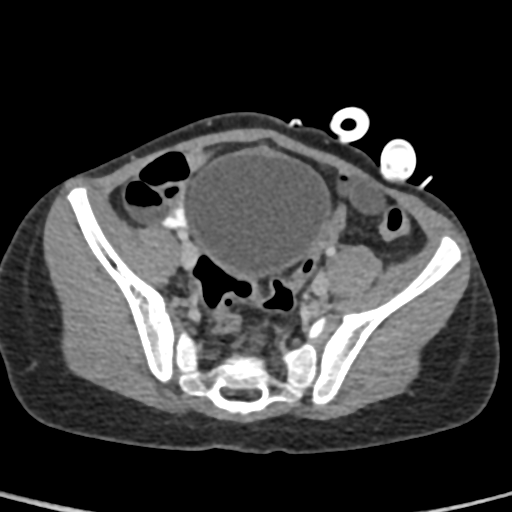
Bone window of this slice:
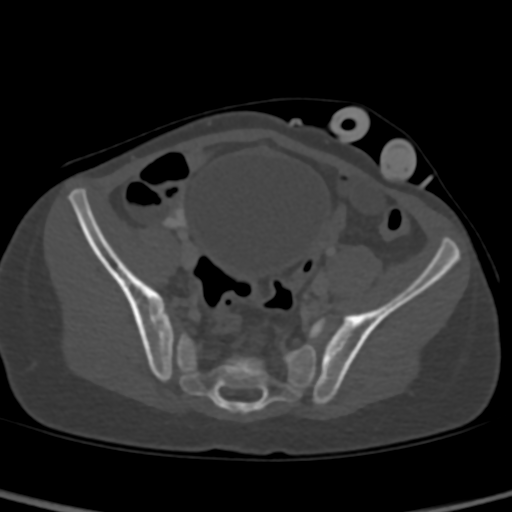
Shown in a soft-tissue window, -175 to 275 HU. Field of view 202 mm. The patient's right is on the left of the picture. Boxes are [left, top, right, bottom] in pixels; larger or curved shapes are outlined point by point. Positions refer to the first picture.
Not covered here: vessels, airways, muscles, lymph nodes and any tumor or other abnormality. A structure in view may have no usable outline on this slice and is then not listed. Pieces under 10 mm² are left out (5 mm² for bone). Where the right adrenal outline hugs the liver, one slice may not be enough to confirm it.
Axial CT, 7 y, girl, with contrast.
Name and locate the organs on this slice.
- Small intestine: outline 171,150 214,152 194,171 188,182 184,197 187,225 169,228 138,222 124,207 123,187 146,162
- Large intestine: outline 341,202 345,204 345,225 337,241 320,253 315,267 296,293 294,311 290,314 277,314 236,302 230,310 241,316 241,328 230,333 212,333 214,322 200,299 198,285 191,275 198,254 203,252 226,271 255,282 265,297 269,293 270,280 274,276 287,280 319,242; outline 340,173 349,174 357,177 379,190 383,195 385,202 381,211 376,214 363,213 346,196 341,195 336,189 336,178; outline 393,205 399,206 406,213 409,219 410,229 407,234 398,235 391,240 387,241 381,236 379,225 382,221 385,209
- Urinary bladder: outline 250,148 273,150 307,165 320,176 329,196 327,222 312,247 295,263 254,276 231,271 210,256 192,231 188,211 189,190 195,176 210,162
- Rectum: [248, 326, 267, 353]
- Bones: outline 75,188 85,189 95,220 119,258 136,276 154,289 164,302 173,331 171,375 165,381 150,369 128,301 84,236 67,197; outline 182,334 193,344 194,370 200,375 228,364 230,360 252,359 260,362 261,369 274,378 278,385 286,383 290,375 285,356 306,344 315,350 315,372 309,384 298,389 301,394 295,400 275,400 260,410 246,413 231,412 217,406 209,397 187,395 180,387 178,377 181,371 177,363 177,346 with a hole 223,385 256,386 262,390 262,396 249,403 228,401 218,391; [309, 318, 324, 337]; outline 445,236 455,242 460,251 460,258 442,277 391,312 374,328 350,364 332,398 322,404 316,403 313,400 313,392 321,372 322,356 326,344 342,324 344,316 375,309 402,292 424,270
- Skin surface: outline 240,110 261,112 289,124 321,130 364,152 389,179 400,184 415,184 433,193 457,217 481,265 499,328 499,371 495,386 485,406 473,418 452,429 417,439 337,453 288,455 170,451 122,445 55,429 33,417 22,406 1,375 1,366 4,366 0,357 1,248 22,219 47,192 67,178 200,118